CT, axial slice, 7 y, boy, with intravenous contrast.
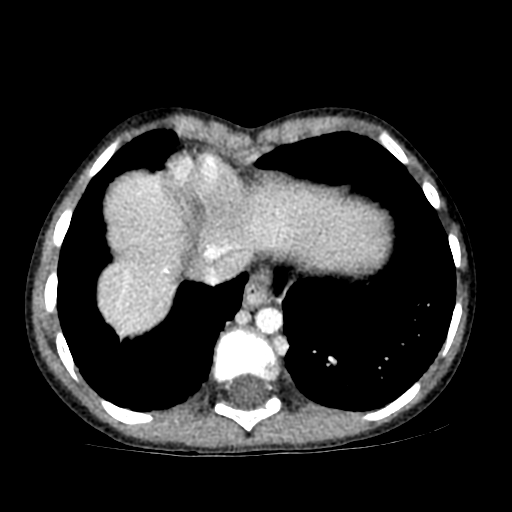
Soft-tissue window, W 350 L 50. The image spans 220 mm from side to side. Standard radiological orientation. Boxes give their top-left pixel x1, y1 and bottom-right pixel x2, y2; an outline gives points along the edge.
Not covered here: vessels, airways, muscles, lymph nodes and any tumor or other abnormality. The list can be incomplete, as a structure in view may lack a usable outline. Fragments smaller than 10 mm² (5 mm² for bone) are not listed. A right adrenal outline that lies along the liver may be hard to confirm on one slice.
Anatomy:
| Structure | Location |
|---|---|
| Right lung | outline [155, 130, 167, 130, 175, 135, 173, 148, 160, 165, 141, 165, 120, 171, 107, 183, 99, 201, 103, 224, 101, 237, 109, 258, 97, 272, 93, 302, 103, 323, 111, 329, 121, 346, 126, 341, 143, 338, 170, 315, 183, 283, 193, 282, 215, 288, 241, 274, 247, 278, 238, 309, 223, 323, 215, 338, 207, 376, 182, 401, 168, 407, 141, 411, 128, 405, 118, 405, 102, 396, 85, 379, 74, 360, 58, 314, 58, 263, 74, 212, 92, 179, 118, 151, 134, 139] |
| Liver | outline [139, 169, 157, 174, 161, 194, 179, 215, 204, 225, 231, 218, 249, 202, 253, 194, 253, 175, 257, 170, 282, 172, 299, 181, 330, 187, 348, 186, 351, 195, 372, 200, 390, 216, 394, 227, 391, 256, 363, 279, 310, 275, 284, 264, 245, 269, 218, 283, 185, 278, 176, 286, 169, 307, 159, 322, 141, 333, 122, 337, 103, 317, 96, 298, 98, 279, 113, 261, 106, 237, 103, 201, 108, 186, 115, 178] |
| Heart | outline [192, 144, 205, 144, 224, 152, 243, 167, 249, 178, 251, 192, 248, 200, 222, 220, 207, 223, 193, 221, 180, 213, 161, 190, 159, 173, 162, 167, 178, 150] |
| Spinal canal | x1=232 y1=376 x2=265 y2=408 |
| Esophagus | x1=243 y1=270 x2=271 y2=310 |
| Left lung | outline [335, 132, 364, 136, 401, 163, 437, 215, 447, 237, 455, 273, 451, 317, 433, 360, 403, 392, 371, 409, 324, 405, 298, 388, 286, 366, 290, 343, 284, 331, 282, 302, 288, 290, 299, 281, 307, 285, 367, 288, 387, 271, 395, 258, 399, 233, 396, 215, 381, 200, 356, 188, 350, 181, 331, 183, 258, 165, 263, 156, 281, 146] with a hole [330, 354, 338, 360, 335, 367, 325, 365]; x1=276 y1=277 x2=282 y2=288 |
| Skeleton | x1=44 y1=273 x2=57 y2=311; x1=53 y1=210 x2=71 y2=245; x1=56 y1=333 x2=76 y2=379; outline [114, 143, 116, 145, 109, 158, 94, 174, 90, 175, 89, 172, 96, 160, 105, 150]; outline [103, 401, 108, 402, 119, 408, 147, 414, 151, 417, 151, 419, 148, 422, 135, 424, 125, 423, 111, 416, 102, 405]; x1=215 y1=330 x2=274 y2=380; outline [272, 398, 276, 398, 279, 400, 279, 409, 275, 413, 257, 421, 249, 430, 244, 428, 232, 418, 219, 414, 215, 410, 216, 405, 219, 403, 222, 403, 233, 409, 243, 411, 256, 410, 264, 408, 266, 403]; outline [415, 384, 419, 385, 419, 389, 416, 394, 399, 409, 380, 419, 374, 420, 366, 419, 364, 417, 367, 414, 383, 409, 395, 401]; x1=381 y1=134 x2=407 y2=162; x1=423 y1=182 x2=439 y2=207; x1=443 y1=304 x2=461 y2=354; x1=449 y1=234 x2=460 y2=266 |
| Outer skin contour | outline [159, 108, 188, 108, 245, 125, 261, 124, 308, 109, 344, 108, 383, 121, 411, 145, 438, 178, 459, 214, 474, 272, 473, 313, 463, 353, 446, 385, 425, 408, 385, 433, 328, 451, 218, 457, 134, 449, 94, 428, 56, 394, 36, 364, 26, 331, 26, 282, 39, 234, 66, 185, 106, 135, 128, 118] |